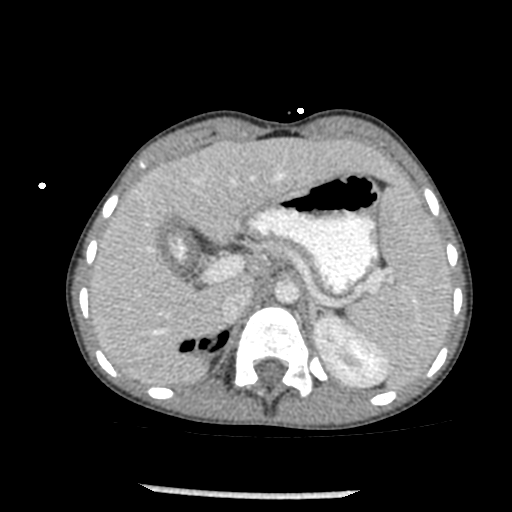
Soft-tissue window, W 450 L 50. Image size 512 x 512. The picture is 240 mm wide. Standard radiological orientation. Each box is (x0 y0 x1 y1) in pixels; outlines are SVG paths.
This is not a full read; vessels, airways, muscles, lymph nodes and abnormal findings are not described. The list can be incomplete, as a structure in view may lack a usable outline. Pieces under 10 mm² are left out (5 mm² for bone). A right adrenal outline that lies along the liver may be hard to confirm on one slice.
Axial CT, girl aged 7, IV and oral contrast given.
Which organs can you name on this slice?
Spinal canal, liver, spleen, stomach, large intestine, left adrenal gland and left kidney.
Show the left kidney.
Outline M322 316L344 320L377 346L388 362L387 376L374 385L362 388L351 387L332 377L313 336V327Z.
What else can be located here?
- Spinal canal: outline M264 357H276L281 359L288 365V368L284 374L278 381L272 385L264 382L256 371V361Z
- Liver: outline M333 137L359 140L383 154L403 176L418 202L378 176L351 169L307 181L253 206L237 219L234 235L228 243L214 240L181 217L165 218L157 228L155 243L162 264L173 276L195 288L248 276L254 287L251 291H231L221 299L223 328L187 337L176 344L178 355L205 359L206 372L198 381L185 385H154L137 381L121 372L107 356L96 334L89 288L94 262L108 225L138 180L160 164L221 140L244 142Z
- Spleen: outline M389 188L406 196L433 221L441 236L452 275L449 324L439 349L419 377L405 385L390 388L387 386L392 373L389 356L352 322L347 313L379 291L390 278L392 266L384 255L380 240V211L384 192Z
- Stomach: outline M170 222H180L183 224L194 235L199 243L201 258L195 271L189 275H180L174 272L167 265L160 251V232L162 228Z; outline M347 173L369 176L381 190L377 215L380 259L372 271L346 293L334 296L320 287L309 265L292 246L279 239L246 235L240 228V222L273 198Z
- Large intestine: outline M225 330H230L231 336L226 348L222 353L217 356L202 355L198 353H182L178 350L179 343L184 340L212 337Z
- Left adrenal gland: (307 297 331 323)
- Bones: (79 288 88 317); (86 240 96 263); (96 350 116 376); (102 195 117 217); (148 387 172 399); outline M267 307L282 308L294 318L308 351L307 365L309 366L313 358L317 357L327 377L321 380L309 371L311 390L304 396L297 388L282 381L288 365L285 360L275 356H265L253 361L257 376L254 383L243 386L235 383L236 358L242 332L250 317Z; (371 391 395 405); (424 188 438 215); (427 348 447 376); (446 244 457 266); (453 288 462 314)
- Skin surface: outline M325 110L362 112L391 128L423 165L449 210L465 248L472 286L467 335L449 372L425 397L391 417L360 427L327 431L189 421L141 406L108 387L88 365L74 336L66 302V279L85 225L127 162L157 134L199 114L235 111L277 123H294Z